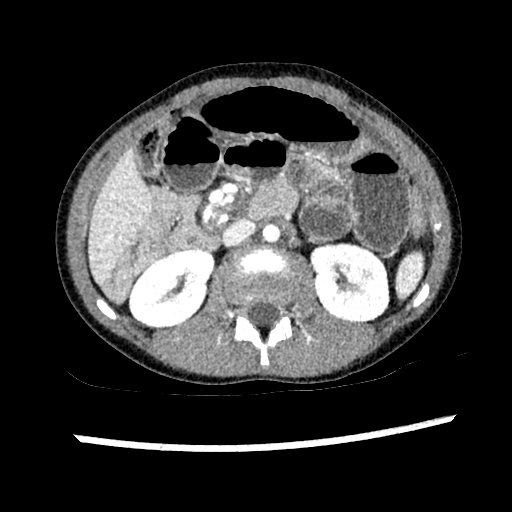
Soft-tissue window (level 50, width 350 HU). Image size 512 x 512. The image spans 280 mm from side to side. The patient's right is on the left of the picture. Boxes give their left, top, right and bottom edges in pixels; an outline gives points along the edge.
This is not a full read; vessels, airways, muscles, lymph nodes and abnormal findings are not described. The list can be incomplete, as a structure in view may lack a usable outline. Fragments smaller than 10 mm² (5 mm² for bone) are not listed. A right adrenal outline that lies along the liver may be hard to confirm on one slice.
CT, axial slice, 9 y, girl, IV contrast given.
Structures:
| Structure | Location |
|---|---|
| Liver | outline (129, 148) (133, 149) (138, 173) (151, 202) (151, 211) (125, 243) (103, 281) (98, 284) (88, 260) (88, 234) (92, 214) (107, 177) |
| Small intestine | outline (253, 84) (295, 88) (331, 102) (352, 115) (383, 144) (401, 168) (409, 187) (410, 220) (403, 244) (394, 255) (386, 258) (370, 250) (351, 232) (322, 243) (296, 241) (272, 219) (249, 219) (251, 187) (236, 179) (219, 177) (204, 193) (196, 213) (197, 225) (209, 236) (219, 236) (218, 247) (213, 251) (190, 247) (157, 258) (137, 275) (121, 304) (112, 302) (103, 293) (102, 285) (132, 236) (153, 211) (149, 186) (164, 187) (166, 184) (161, 164) (161, 141) (166, 130) (193, 102) |
| Right kidney | outline (194, 249) (207, 252) (213, 259) (213, 267) (205, 280) (205, 293) (198, 308) (186, 320) (175, 325) (153, 326) (138, 320) (130, 309) (130, 293) (138, 278) (160, 259) (176, 252) |
| Large intestine | outline (176, 107) (184, 107) (185, 111) (178, 115) (166, 127) (161, 136) (158, 150) (158, 160) (161, 170) (160, 173) (155, 178) (145, 177) (140, 173) (138, 167) (134, 143) (142, 132) (161, 115); left=411, top=184, right=428, bottom=239 |
| Spinal canal | left=246, top=302, right=280, bottom=328 |
| Left kidney | outline (327, 244) (359, 246) (381, 261) (387, 277) (388, 302) (379, 315) (368, 320) (349, 320) (330, 313) (322, 305) (315, 288) (317, 272) (311, 254) (317, 247) |
| Spleen | left=395, top=248, right=423, bottom=299 |
| Bones | left=97, top=299, right=115, bottom=318; outline (239, 316) (245, 318) (252, 325) (258, 333) (260, 341) (263, 344) (266, 344) (268, 342) (270, 332) (283, 317) (287, 317) (289, 319) (291, 335) (285, 339) (278, 341) (273, 346) (268, 345) (266, 347) (268, 360) (268, 363) (266, 365) (263, 365) (261, 363) (261, 351) (258, 347) (255, 346) (249, 340) (236, 339) (236, 321); left=240, top=250, right=285, bottom=273; left=413, top=284, right=429, bottom=306 |
| Skin surface | outline (245, 62) (316, 66) (361, 88) (401, 118) (429, 145) (444, 166) (455, 192) (461, 220) (461, 255) (455, 280) (444, 302) (403, 345) (372, 366) (342, 379) (310, 385) (269, 381) (197, 385) (160, 375) (129, 359) (97, 335) (70, 302) (60, 278) (55, 246) (58, 207) (68, 178) (88, 147) (116, 120) (174, 82) (207, 68) |